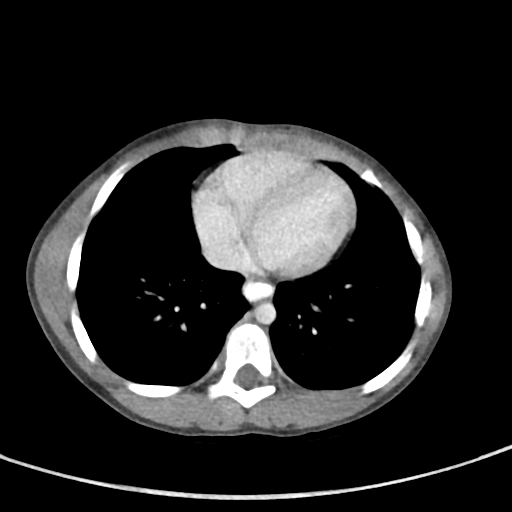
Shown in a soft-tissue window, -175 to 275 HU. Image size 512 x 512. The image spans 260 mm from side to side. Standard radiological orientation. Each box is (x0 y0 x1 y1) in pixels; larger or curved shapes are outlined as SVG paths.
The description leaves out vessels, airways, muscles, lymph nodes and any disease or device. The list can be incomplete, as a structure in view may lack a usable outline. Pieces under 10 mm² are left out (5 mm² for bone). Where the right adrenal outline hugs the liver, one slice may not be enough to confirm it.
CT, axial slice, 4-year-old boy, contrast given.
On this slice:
Right lung: outline M222 146H229L232 150L202 168L191 181L186 218L204 260L213 268L234 272L242 278L239 292L247 308L227 330L219 351L205 372L193 381L168 385L128 379L100 356L80 314L76 290L88 229L121 180L139 164L176 148L203 150Z with a hole M144 289L166 299L161 302L154 296H147L142 291Z with a hole M182 318L188 327L187 332L179 328Z
Heart: outline M261 150L290 152L318 162L344 182L353 198L355 213L352 225L324 264L309 273L292 277L246 274L214 266L202 249L193 209L195 192L223 163Z
Vertebral canal: outline M246 364L252 365L259 374L261 379L258 385L251 389H244L238 386L234 380L235 373Z
Esophagus: outline M250 279H260L270 282L273 285L272 295L268 299L257 303H252L248 301L243 294L242 286L245 282Z
Left lung: outline M343 168L383 195L397 213L417 266V296L409 336L398 355L385 368L355 385L314 389L293 379L276 356L270 336V329L278 318L274 297L280 284L288 283L296 288L300 281L324 273L342 256L354 237L360 224L358 198Z with a hole M308 301L324 312L318 314L313 311Z with a hole M297 313L303 316L304 327L301 330L297 328Z
Bone: outline M81 235L82 238L80 242V258L77 280L74 288L71 289L67 282V264L72 246L78 237Z; outline M72 311L80 320L93 347L95 352V357L93 361H91L86 356L78 343L72 325Z; outline M123 165H126L121 170V177L101 206L91 214L94 201L101 187L107 179Z; outline M131 383L140 385L170 386L178 388V390L175 393L168 396L150 397L140 395L132 391L128 387V384Z; outline M243 324L256 325L267 338L271 371L269 375L264 376L251 363H245L237 370L232 381L246 391L270 385L275 388L271 394L249 407L243 406L227 395L210 397V388L219 382L226 368V348L229 336L234 329Z; (361 170 381 186); outline M408 348L407 351L410 356L405 365L387 383L381 387L368 392H364L363 387L370 380L389 367Z; outline M405 217L413 225L419 235L421 245L423 248L421 262L418 260L408 239L404 219Z; outline M422 280L425 283H429L431 296L429 311L424 318L422 324L419 325L416 318V307Z
Body surface (skin): outline M196 118L299 124L338 136L381 163L429 220L450 269L449 312L441 334L420 371L382 406L344 425L305 435H178L147 427L113 409L81 383L53 349L33 311L26 285L28 257L41 227L65 196L124 144L159 126Z